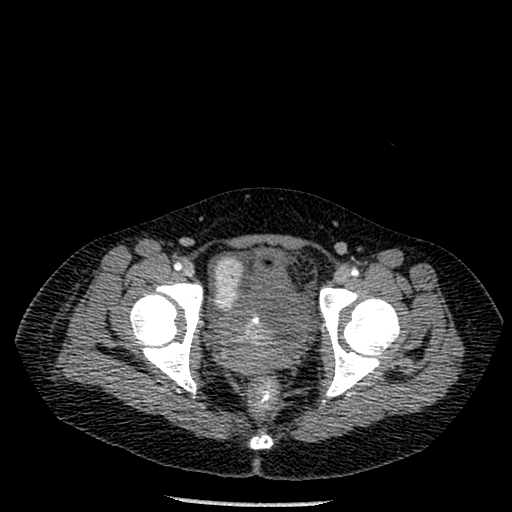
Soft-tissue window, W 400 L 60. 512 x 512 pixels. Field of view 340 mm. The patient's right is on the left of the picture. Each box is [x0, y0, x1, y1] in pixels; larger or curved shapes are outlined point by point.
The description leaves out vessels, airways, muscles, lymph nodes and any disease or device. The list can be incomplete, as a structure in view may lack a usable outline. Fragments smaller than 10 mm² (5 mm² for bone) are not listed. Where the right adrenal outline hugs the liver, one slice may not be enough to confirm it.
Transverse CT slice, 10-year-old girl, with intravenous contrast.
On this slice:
Right femoral head: outline 150,295 157,295 164,298 175,310 173,318 175,333 168,341 158,345 142,341 136,335 131,321 131,313 134,306 142,298; 8.0 cm². Small intestine: outline 227,251 236,251 240,253 245,258 246,267 236,305 230,311 222,312 217,310 212,304 209,290 208,265 210,259 214,255; 8.3 cm². The uterus and cervix are at outline 224,346 240,346 255,352 261,357 263,361 261,368 254,372 240,373 223,367 217,361 216,355 218,350; 4.5 cm². Urinary bladder: outline 265,248 279,250 284,255 287,279 303,301 310,317 309,338 292,350 271,350 254,346 243,333 244,321 254,297 252,257 256,251; 21.5 cm². The rectum is at outline 262,374 272,375 277,380 280,391 279,398 271,414 263,420 258,420 250,413 246,399 246,392 249,381 253,377; 5.5 cm². Left femoral head at outline 369,299 378,299 388,303 395,311 399,324 399,330 395,339 383,352 377,355 367,355 357,352 347,342 344,334 344,330 351,321 355,308 363,301; 10.4 cm². The other bones are at outline 177,283 196,284 202,291 198,322 189,348 188,367 195,384 194,392 179,385 152,363 143,352 143,349 146,347 151,348 154,346 160,348 173,342 181,344 184,341 187,325 185,310 169,295 157,289 159,286; outline 263,436 268,436 270,438 271,444 269,447 262,447 256,449 250,445 250,442 254,437 261,438; outline 324,288 342,288 356,295 353,301 338,312 337,342 339,346 346,353 355,351 362,357 373,356 379,362 370,372 353,385 341,393 332,396 328,395 327,391 334,378 335,358 331,338 320,308 320,292. Skin surface at outline 256,187 286,188 314,194 386,228 436,244 463,262 490,295 499,312 500,325 487,364 459,410 419,451 378,469 337,479 269,481 258,477 215,477 163,467 103,443 59,418 39,391 22,359 16,334 36,293 67,258 107,234 216,194.